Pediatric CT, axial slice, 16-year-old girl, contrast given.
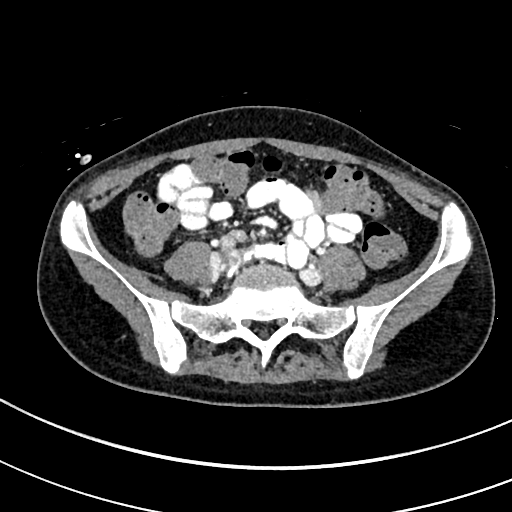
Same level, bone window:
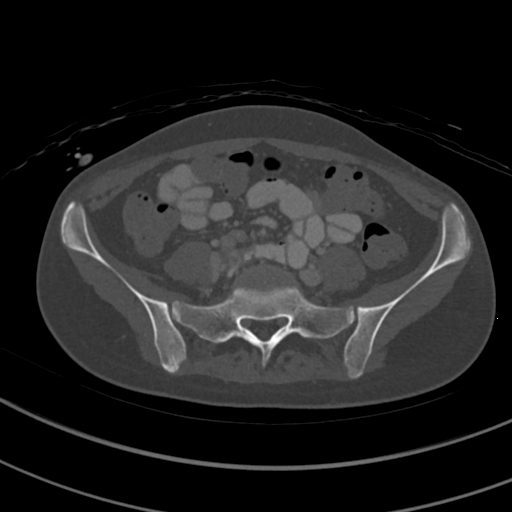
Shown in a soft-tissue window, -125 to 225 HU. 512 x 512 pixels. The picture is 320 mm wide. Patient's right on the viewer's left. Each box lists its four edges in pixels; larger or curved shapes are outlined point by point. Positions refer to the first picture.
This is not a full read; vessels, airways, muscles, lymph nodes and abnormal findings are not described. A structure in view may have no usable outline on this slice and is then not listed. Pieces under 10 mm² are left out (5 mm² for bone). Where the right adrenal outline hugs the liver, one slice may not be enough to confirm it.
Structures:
| Structure | Location |
|---|---|
| Small intestine | outline (181, 162) (188, 164) (191, 173) (197, 180) (213, 188) (213, 202) (227, 201) (230, 204) (233, 210) (231, 217) (210, 222) (205, 227) (195, 230) (186, 229) (181, 224) (181, 212) (177, 204) (158, 198) (156, 195) (156, 187) (160, 176); outline (264, 175) (281, 176) (299, 188) (317, 190) (319, 203) (326, 214) (354, 212) (361, 219) (361, 230) (346, 243) (323, 240) (308, 253) (301, 269) (266, 259) (252, 259) (228, 277) (220, 244) (223, 234) (239, 228) (247, 234) (251, 243) (267, 243) (277, 241) (291, 228) (291, 221) (276, 203) (254, 209) (246, 205) (246, 191); outline (265, 213) (271, 214) (276, 219) (278, 226) (275, 229) (270, 229) (262, 225) (250, 223) (252, 219) |
| Large intestine | outline (134, 190) (146, 191) (156, 202) (159, 200) (170, 202) (179, 211) (177, 224) (165, 240) (162, 249) (152, 257) (143, 257) (138, 254) (134, 248) (132, 238) (123, 230) (122, 206) (127, 196); outline (245, 149) (251, 149) (255, 153) (256, 163) (249, 172) (247, 186) (241, 195) (223, 195) (215, 181) (208, 182) (198, 179) (190, 168) (191, 161) (198, 156) (214, 155) (220, 158) (226, 158) (235, 152); outline (268, 153) (272, 153) (279, 156) (285, 162) (283, 169) (277, 174) (268, 174) (261, 169) (262, 157); outline (329, 163) (356, 166) (367, 173) (371, 189) (380, 195) (384, 205) (385, 217) (380, 221) (404, 238) (409, 251) (405, 258) (390, 261) (381, 269) (373, 269) (365, 263) (360, 254) (362, 231) (366, 221) (376, 218) (357, 210) (331, 213) (325, 211) (320, 200) (320, 194) (326, 185) (321, 178) (321, 170) |
| Bones | outline (72, 201) (82, 207) (90, 239) (99, 254) (133, 288) (149, 298) (166, 302) (171, 316) (172, 303) (176, 300) (193, 306) (212, 306) (227, 299) (237, 287) (264, 292) (276, 287) (294, 286) (306, 300) (317, 306) (352, 306) (355, 317) (329, 337) (304, 337) (297, 332) (288, 334) (271, 350) (264, 365) (262, 351) (242, 337) (235, 335) (222, 342) (214, 342) (200, 337) (193, 329) (172, 318) (185, 344) (185, 358) (175, 372) (169, 372) (160, 362) (152, 324) (138, 297) (113, 270) (90, 255) (71, 249) (62, 241) (61, 221) with a hole (284, 317) (287, 323) (265, 341) (240, 323) (246, 318) (269, 320); outline (451, 203) (463, 215) (466, 235) (470, 242) (469, 250) (462, 259) (445, 265) (429, 275) (393, 306) (377, 331) (362, 373) (357, 377) (350, 377) (344, 363) (344, 347) (358, 322) (357, 307) (375, 306) (391, 301) (426, 272) (437, 255) (441, 242) (442, 215) |
| Skin surface | outline (250, 104) (305, 108) (348, 124) (448, 186) (467, 205) (489, 256) (495, 287) (495, 313) (485, 344) (450, 381) (420, 395) (353, 407) (296, 409) (287, 406) (208, 405) (143, 393) (111, 383) (77, 363) (56, 340) (40, 309) (36, 272) (48, 221) (68, 183) (95, 164) (175, 122) (219, 108) |